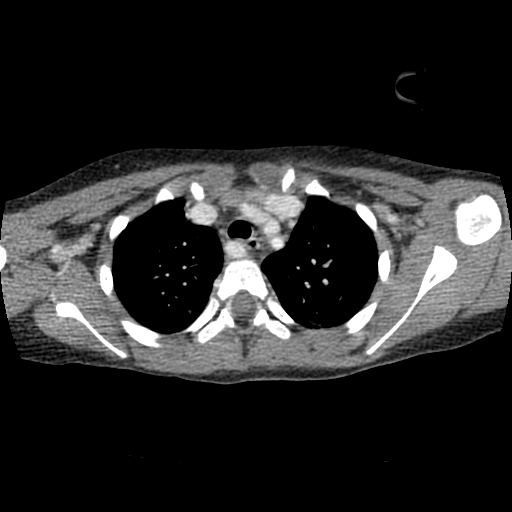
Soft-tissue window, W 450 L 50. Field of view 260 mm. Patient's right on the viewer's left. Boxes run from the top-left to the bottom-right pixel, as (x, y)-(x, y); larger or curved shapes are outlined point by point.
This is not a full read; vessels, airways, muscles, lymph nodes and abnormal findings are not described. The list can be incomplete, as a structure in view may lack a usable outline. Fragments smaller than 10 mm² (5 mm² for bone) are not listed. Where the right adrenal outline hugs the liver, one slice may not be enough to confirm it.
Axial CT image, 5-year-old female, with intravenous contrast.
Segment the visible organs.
Right lung: outline (174, 200) (182, 202) (185, 223) (209, 228) (217, 237) (221, 248) (221, 267) (211, 282) (203, 308) (183, 328) (166, 333) (139, 321) (118, 295) (114, 284) (114, 248) (129, 224) (156, 206)
Spinal canal: outline (240, 293) (248, 294) (252, 298) (255, 306) (253, 315) (250, 319) (246, 321) (239, 321) (234, 316) (231, 308) (234, 298)
Esophagus: (245, 237)-(259, 250)
Left lung: outline (314, 196) (355, 214) (370, 231) (377, 254) (377, 273) (366, 300) (350, 317) (334, 325) (311, 320) (308, 324) (296, 321) (282, 305) (262, 268) (266, 258) (286, 246) (308, 201)
Bones: (0, 247)-(6, 268); outline (62, 302) (72, 303) (79, 310) (89, 324) (106, 341) (115, 348) (122, 351) (125, 354) (125, 356) (122, 357) (110, 349) (85, 324) (76, 318) (70, 316) (63, 317) (57, 315) (55, 309) (56, 305); (99, 265)-(112, 294); (110, 216)-(128, 238); outline (127, 320) (133, 324) (144, 327) (153, 332) (155, 334) (153, 340) (158, 345) (156, 347) (149, 346) (140, 343) (133, 338) (123, 325) (123, 322); (156, 188)-(173, 202); (189, 298)-(218, 330); (192, 185)-(203, 199); outline (225, 308) (227, 308) (230, 313) (233, 320) (233, 325) (230, 326) (224, 323) (221, 329) (214, 336) (203, 343) (200, 342) (198, 340) (198, 334) (209, 323) (214, 322) (219, 317) (221, 311); outline (243, 260) (250, 262) (259, 270) (267, 291) (266, 295) (261, 298) (250, 293) (246, 289) (239, 289) (234, 294) (221, 299) (217, 293) (219, 287) (215, 284) (219, 282) (217, 281) (221, 281) (223, 279) (225, 271) (232, 262) (239, 262); outline (261, 309) (265, 310) (269, 320) (278, 321) (287, 329) (289, 332) (289, 336) (287, 338) (284, 339) (272, 333) (266, 326) (265, 322) (258, 324) (255, 324) (253, 322) (256, 314); (267, 299)-(292, 323); (282, 169)-(294, 191); (305, 180)-(328, 195); outline (373, 303) (375, 303) (375, 307) (370, 318) (356, 333) (352, 333) (348, 325) (349, 321) (358, 312); (356, 204)-(376, 229); outline (436, 246) (442, 246) (456, 259) (456, 268) (453, 273) (431, 287) (414, 305) (408, 315) (397, 328) (370, 354) (367, 353) (367, 351) (403, 317) (414, 302) (424, 274) (431, 263) (434, 248); (378, 251)-(390, 281); outline (482, 195) (489, 196) (495, 202) (500, 213) (501, 223) (499, 229) (489, 239) (477, 244) (467, 244) (458, 236) (456, 211) (461, 203) (470, 203)
Skin surface: outline (308, 144) (355, 146) (492, 176) (510, 207) (511, 229) (510, 304) (497, 328) (454, 349) (418, 355) (342, 377) (307, 381) (207, 383) (94, 365) (41, 363) (28, 358) (20, 350) (1, 304) (1, 210) (13, 200) (91, 162) (126, 150) (241, 149)